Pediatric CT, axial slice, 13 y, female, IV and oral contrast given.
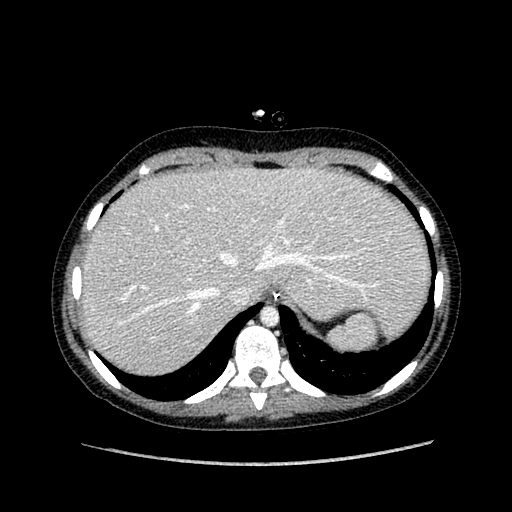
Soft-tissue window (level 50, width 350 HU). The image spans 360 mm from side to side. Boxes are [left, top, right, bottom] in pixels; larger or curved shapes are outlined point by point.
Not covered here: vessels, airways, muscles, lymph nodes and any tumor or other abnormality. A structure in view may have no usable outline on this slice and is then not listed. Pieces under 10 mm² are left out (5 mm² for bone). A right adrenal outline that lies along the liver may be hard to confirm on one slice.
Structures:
Liver: outline 226,168 332,170 364,180 396,198 419,228 430,265 427,296 413,322 389,340 374,315 363,307 350,308 328,321 319,321 310,317 283,287 269,284 257,300 235,313 195,356 172,371 139,375 108,361 90,340 82,307 86,259 101,219 115,201 145,180 175,172. The right lung is at outline 258,305 257,312 243,325 235,337 227,363 221,373 207,386 187,397 171,400 146,397 130,389 112,372 112,368 115,368 126,374 148,378 171,374 200,354 237,315. The vertebral canal is at outline 255,367 261,367 265,370 265,377 260,382 254,381 249,373 250,370. Esophagus: outline 273,288 281,289 284,293 283,298 278,302 271,302 267,299 268,291. Left lung: outline 283,306 292,312 297,321 297,328 295,330 298,335 297,339 289,343 286,342 285,337 287,334 283,331 280,322 280,309; outline 427,304 432,308 431,322 420,348 399,370 371,389 360,393 328,391 305,379 292,364 291,349 299,348 301,342 308,337 318,340 340,356 377,352 399,340 414,325. Spleen: outline 357,313 366,313 372,317 378,334 376,340 371,345 361,349 345,349 332,344 327,338 328,333 336,326 342,325 350,316. Bone at outline 76,267 79,268 82,278 81,291 77,298 74,297 71,286 72,273 74,268; outline 100,203 102,205 102,208 99,217 94,225 90,229 88,229 87,221 89,215 92,210; outline 90,352 92,352 114,376 119,384 119,387 114,387 101,376 90,359; [140, 166, 148, 173]; outline 229,362 233,364 235,372 218,393 200,402 186,402 187,399 211,385 223,373; outline 250,326 268,330 274,336 280,357 278,366 280,368 282,363 287,360 299,377 317,388 323,395 311,396 298,391 285,378 279,384 262,387 261,384 266,378 267,371 258,365 252,367 248,372 250,379 255,384 254,387 232,385 230,382 239,372 235,360 237,340 240,334; outline 251,392 263,392 266,395 263,405 260,409 258,409 252,401 250,396; outline 378,162 388,170 391,175 391,179 386,180 371,173; outline 412,362 415,362 415,367 412,372 401,383 388,392 380,393 389,380; outline 421,207 428,212 433,221 434,231 431,234 426,229 420,216; outline 438,272 441,272 442,274 443,285 442,298 439,305 437,306 434,300 434,291 436,276. The body surface (skin) is at outline 185,126 254,128 257,131 312,127 352,130 385,146 426,189 443,214 455,243 461,272 461,296 447,350 432,376 414,395 389,409 339,423 297,429 227,432 157,425 114,407 84,386 60,351 52,321 52,275 62,238 88,193 126,153 155,134.